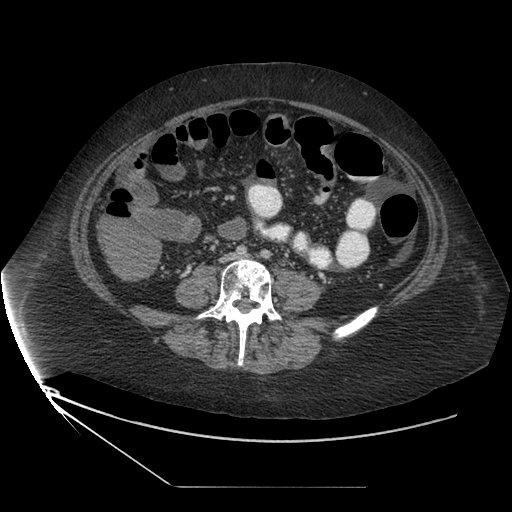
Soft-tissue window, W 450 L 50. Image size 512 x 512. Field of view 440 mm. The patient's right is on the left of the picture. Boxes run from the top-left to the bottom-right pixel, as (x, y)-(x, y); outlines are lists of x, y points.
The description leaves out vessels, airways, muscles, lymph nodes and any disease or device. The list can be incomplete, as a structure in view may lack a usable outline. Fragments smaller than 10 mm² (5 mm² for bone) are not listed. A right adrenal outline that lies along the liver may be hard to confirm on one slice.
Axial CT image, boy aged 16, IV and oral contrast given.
On this slice:
Large intestine at outline (114, 186) (123, 186) (129, 191) (132, 198) (131, 215) (134, 223) (157, 239) (160, 245) (159, 260) (155, 269) (148, 276) (133, 282) (124, 281) (110, 268) (98, 238) (98, 216) (108, 191); outline (386, 175) (407, 182) (412, 188) (418, 204) (418, 220) (415, 229) (408, 237) (398, 242) (385, 238) (381, 230) (376, 207) (366, 196) (368, 188). Small intestine: outline (238, 107) (251, 109) (264, 119) (275, 113) (283, 114) (289, 121) (305, 114) (316, 114) (327, 119) (339, 132) (362, 132) (381, 145) (385, 169) (362, 194) (373, 207) (375, 219) (366, 235) (368, 255) (358, 267) (346, 272) (315, 269) (286, 242) (259, 239) (252, 233) (240, 183) (260, 155) (270, 161) (278, 179) (282, 209) (274, 221) (287, 222) (295, 230) (305, 231) (316, 244) (336, 246) (340, 233) (346, 227) (344, 212) (358, 192) (358, 187) (338, 171) (328, 199) (316, 205) (311, 203) (319, 182) (305, 170) (296, 144) (291, 139) (280, 148) (272, 148) (264, 142) (259, 130) (247, 137) (232, 136) (221, 146) (209, 139) (199, 150) (180, 144) (179, 161) (185, 172) (178, 181) (167, 180) (150, 162) (146, 163) (145, 177) (157, 192) (155, 207) (197, 216) (202, 225) (195, 240) (182, 243) (165, 239) (136, 221) (133, 192) (115, 180) (126, 157) (152, 136) (182, 122); outline (236, 216) (240, 216) (245, 220) (247, 224) (246, 235) (238, 239) (226, 239) (222, 237) (217, 232) (216, 228) (223, 222) (228, 221). Bones at outline (240, 258) (258, 262) (267, 270) (272, 280) (270, 284) (271, 302) (281, 318) (271, 320) (264, 313) (261, 317) (261, 323) (252, 322) (247, 327) (243, 361) (241, 365) (238, 365) (240, 330) (237, 322) (235, 320) (227, 322) (224, 315) (220, 319) (213, 316) (199, 319) (197, 317) (216, 304) (220, 296) (222, 272) with a hole (242, 295) (256, 301) (259, 304) (258, 307) (247, 314) (241, 313) (232, 303); outline (371, 308) (375, 308) (376, 311) (373, 317) (364, 325) (347, 335) (341, 337) (337, 336) (335, 332) (339, 327) (349, 323) (360, 314). The skin surface is at outline (237, 62) (297, 62) (340, 72) (392, 100) (430, 137) (457, 179) (509, 286) (499, 333) (481, 370) (410, 403) (329, 421) (265, 421) (217, 412) (203, 413) (139, 397) (73, 373) (41, 385) (36, 380) (6, 314) (0, 290) (1, 268) (32, 226) (73, 158) (119, 108) (151, 86) (177, 74).